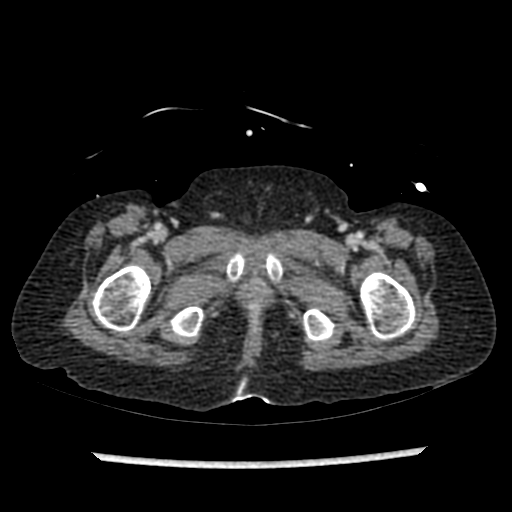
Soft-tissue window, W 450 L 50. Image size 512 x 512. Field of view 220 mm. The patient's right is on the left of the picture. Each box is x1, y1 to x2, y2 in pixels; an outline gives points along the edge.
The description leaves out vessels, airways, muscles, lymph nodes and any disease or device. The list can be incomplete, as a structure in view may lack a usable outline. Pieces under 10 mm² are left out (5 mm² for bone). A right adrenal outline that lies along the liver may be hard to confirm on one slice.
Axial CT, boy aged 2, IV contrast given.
Structures:
- Right proximal femur: outline [127, 267, 143, 270, 150, 287, 137, 322, 127, 329, 109, 329, 102, 325, 95, 315, 94, 297, 108, 278]
- Left proximal femur: outline [373, 273, 382, 273, 390, 277, 408, 293, 413, 302, 414, 318, 405, 332, 398, 336, 381, 338, 375, 333, 370, 324, 360, 289, 366, 279]
- Other bones: outline [191, 306, 198, 307, 202, 311, 202, 318, 199, 323, 200, 324, 197, 332, 195, 335, 192, 336, 180, 335, 175, 332, 172, 328, 171, 320, 178, 313]; x1=227 y1=254 x2=243 y2=279; x1=266 y1=254 x2=284 y2=281; outline [310, 309, 318, 310, 333, 324, 332, 333, 329, 337, 318, 340, 314, 340, 308, 337, 304, 325, 304, 314]
- Outer skin contour: outline [260, 165, 293, 166, 319, 173, 363, 208, 414, 202, 448, 221, 475, 258, 493, 305, 494, 340, 480, 366, 444, 385, 374, 399, 298, 406, 245, 400, 208, 411, 188, 411, 92, 391, 61, 373, 32, 364, 23, 356, 13, 331, 16, 302, 48, 241, 71, 212, 99, 196, 126, 190, 168, 199, 208, 171]